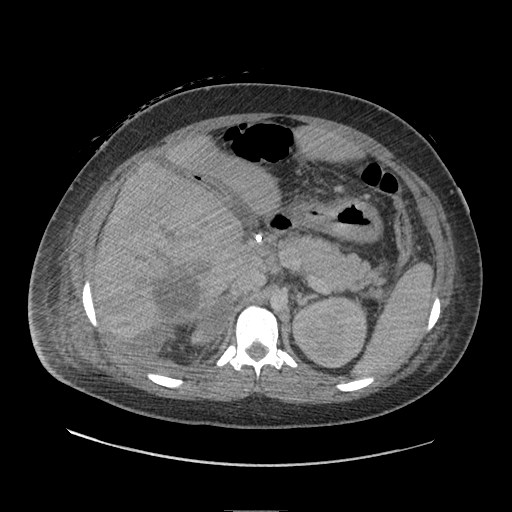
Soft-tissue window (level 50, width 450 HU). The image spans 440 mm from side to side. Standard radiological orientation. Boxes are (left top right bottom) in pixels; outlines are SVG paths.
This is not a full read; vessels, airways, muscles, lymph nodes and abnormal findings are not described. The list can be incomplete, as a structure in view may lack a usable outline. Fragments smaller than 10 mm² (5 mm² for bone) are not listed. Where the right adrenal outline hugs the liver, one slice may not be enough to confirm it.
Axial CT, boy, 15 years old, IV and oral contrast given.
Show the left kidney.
Outline M331 297L355 300L362 306L367 317V328L361 349L354 357L336 367L321 365L310 359L296 342L292 331V320L296 313L312 303Z.
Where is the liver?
Outline M201 134L209 137L226 154L267 171L277 183L278 203L247 234L254 250L265 258L266 268L240 275L195 318L178 324L151 343H117L104 331L95 302V255L102 228L120 189L134 172L160 153Z; outline M299 126H314L339 134L360 148L364 155L360 158L336 162L310 159L300 151L296 142L295 128Z.
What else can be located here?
- Right adrenal gland: outline M230 290L233 294V311L227 325L217 338L211 343L205 345L196 344L192 340L191 336L197 321L203 312L216 299Z
- Large intestine: outline M259 120H270L291 127L296 147L294 154L288 160L276 165H262L245 161L228 150L221 135L226 127Z; outline M370 160H377L384 164L393 172L399 181L400 195L411 234V253L407 262L399 271L396 270L399 252L394 236V215L396 209L392 199L385 193L365 186L358 177L362 167Z
- Spinal canal: outline M254 343L262 345L265 349L263 356L260 358H253L248 352V347Z
- Duodenum: outline M285 207L288 208V214L293 223L294 230L291 233L280 235L272 248L263 255L253 244L252 236L256 232L265 231L267 228L265 219L273 212Z
- Pancreas: outline M298 234L314 235L327 239L346 255L354 252L386 278V283L363 286L355 292L343 289L335 293L321 279L302 270L301 253L297 247L286 246L278 250V243L282 238Z
- Stomach: outline M346 196L364 201L376 209L383 227L379 240L362 243L340 239L299 225L290 214V206L302 200L318 199L327 203Z
- Spleen: outline M417 263H427L433 270L429 306L421 329L409 347L388 365L368 375H354L352 370L364 354L396 284Z
- Skeleton: outline M86 283H88L90 288V294L95 313V325L91 322L88 317L83 304L82 296L84 286Z; outline M149 374L162 375L177 379L180 380L181 383L175 387H168L156 383L150 379L148 376Z; outline M251 306L262 308L273 315L277 325L276 348L290 356L296 364L295 367L283 362L277 368L268 363L264 364L259 369V374H257L255 368L248 364H242L239 369H236L228 361L220 366L217 364L218 360L230 346L237 348L236 325L238 318L243 311Z with a hole M256 340L268 348L266 355L257 362L245 352V349Z; outline M364 378H372V381L361 388L350 391H344L338 387L339 384H346L351 381Z; outline M436 299L439 301V315L434 324L430 328H428L430 313Z
- Outer skin contour: outline M226 81L307 86L348 94L382 106L420 132L449 171L465 199L479 245L481 300L473 333L462 356L449 374L423 396L389 413L340 425L292 426L287 429L190 425L133 413L83 393L55 378L40 362L28 325V288L40 241L68 187L99 143L129 114L164 94L198 84Z